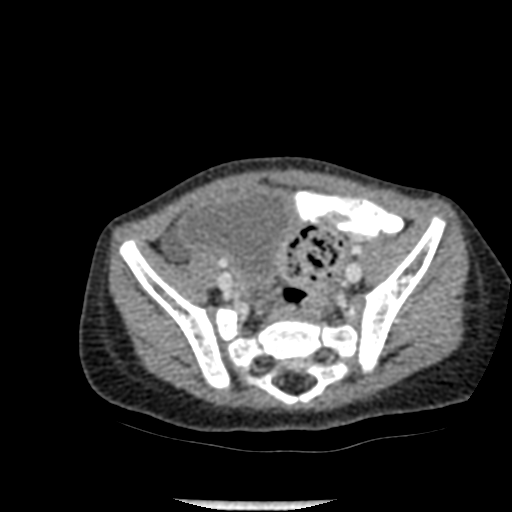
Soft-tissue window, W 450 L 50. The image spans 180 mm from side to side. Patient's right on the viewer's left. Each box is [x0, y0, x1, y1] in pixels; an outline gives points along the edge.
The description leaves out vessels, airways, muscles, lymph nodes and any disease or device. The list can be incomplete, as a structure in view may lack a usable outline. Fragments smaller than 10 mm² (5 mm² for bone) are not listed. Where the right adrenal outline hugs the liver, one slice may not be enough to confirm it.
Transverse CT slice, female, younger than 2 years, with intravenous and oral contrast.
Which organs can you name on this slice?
Urinary bladder and large intestine.
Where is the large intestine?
Outline 303,191 361,198 389,212 399,222 391,235 361,244 359,277 342,302 333,309 310,314 290,301 277,272 282,249 297,222 297,194.
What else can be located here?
- Urinary bladder: outline 248,194 280,196 290,218 289,229 277,252 273,276 259,294 241,284 227,261 209,255 178,255 168,245 175,224 193,209 222,198
- Skeleton: outline 130,240 135,243 148,265 166,284 192,305 205,311 215,336 221,362 229,378 226,387 217,388 208,382 178,323 144,288 120,253 124,242; [216, 308, 237, 340]; outline 280,321 298,321 319,326 318,340 321,345 305,357 280,359 263,351 256,354 246,366 237,365 234,362 228,349 228,346 233,341 238,338 245,340 254,339 257,348 262,350 264,347 259,342 258,335 268,326; outline 338,363 342,363 347,368 347,371 339,379 336,379 326,385 319,394 315,395 306,402 298,400 294,403 286,403 269,393 267,390 254,383 251,383 249,380 249,378 260,379 270,374 270,383 274,387 287,395 298,397 309,392 318,383 317,378 308,371 311,366 315,365 321,367 329,367; [322, 325, 357, 357]; outline 434,217 443,221 444,226 429,265 395,315 396,321 390,325 374,366 370,370 364,370 358,355 362,336 362,317 366,306 365,297 385,281 412,251
- Outer skin contour: outline 264,156 318,159 435,192 452,201 468,216 510,271 507,299 510,308 481,374 465,396 435,409 377,417 324,430 210,433 177,427 126,410 106,400 93,388 80,360 78,333 90,264 103,231 123,213 198,172 233,160